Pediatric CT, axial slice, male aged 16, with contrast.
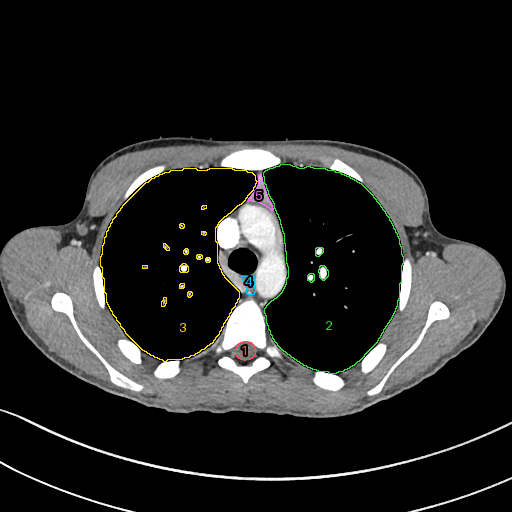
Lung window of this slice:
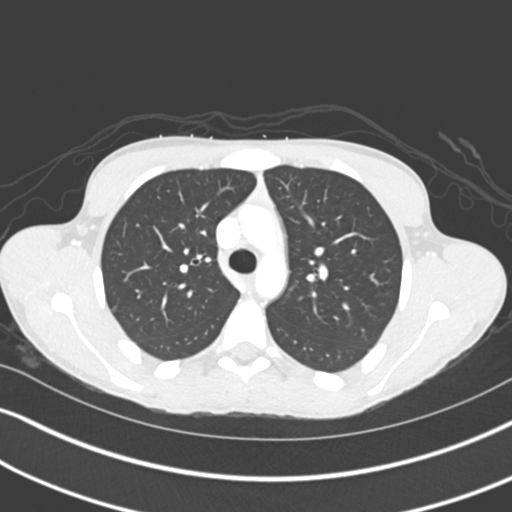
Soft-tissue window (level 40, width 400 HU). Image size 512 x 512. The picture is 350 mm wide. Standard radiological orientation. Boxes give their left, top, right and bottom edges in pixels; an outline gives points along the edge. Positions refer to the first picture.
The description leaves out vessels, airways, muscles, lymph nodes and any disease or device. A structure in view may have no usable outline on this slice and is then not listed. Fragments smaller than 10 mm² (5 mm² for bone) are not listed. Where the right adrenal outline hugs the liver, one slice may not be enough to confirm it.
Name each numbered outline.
1: spinal canal
2: left lung
3: right lung
4: esophagus
5: thymus
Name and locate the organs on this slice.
[{"structure": "spinal canal", "location": ["left=235, top=341, right=255, bottom=360"]},
{"structure": "right lung", "location": ["outline (183, 168) (246, 170) (252, 172) (257, 181) (245, 200) (215, 228) (217, 262) (224, 276) (239, 291) (235, 306) (212, 343) (189, 357) (163, 361) (142, 350) (112, 314) (106, 302) (100, 256) (106, 231) (122, 205) (151, 178) with a hole (183, 263) (188, 267) (186, 272) (179, 270)"]},
{"structure": "left lung", "location": ["outline (280, 164) (334, 170) (361, 183) (385, 211) (399, 238) (403, 263) (395, 311) (377, 342) (359, 361) (343, 371) (329, 373) (303, 365) (277, 345) (266, 323) (264, 308) (282, 291) (288, 276) (284, 234) (263, 176) (265, 170) with a hole (317, 247) (323, 249) (318, 256) (315, 254) with a hole (321, 265) (328, 271) (323, 280) (318, 271)"]},
{"structure": "thymus", "location": ["outline (259, 174) (261, 174) (265, 191) (273, 208) (272, 210) (257, 201) (248, 200) (248, 198) (258, 184)"]},
{"structure": "esophagus", "location": ["left=241, top=275, right=255, bottom=294"]},
{"structure": "bones", "location": ["outline (56, 293) (64, 293) (69, 296) (72, 302) (73, 317) (80, 333) (110, 366) (128, 379) (140, 385) (142, 387) (139, 390) (132, 389) (128, 386) (125, 387) (118, 385) (111, 380) (107, 368) (103, 362) (81, 339) (68, 315) (64, 312) (56, 311) (52, 307) (51, 299)", "left=93, top=267, right=104, bottom=307", "left=118, top=340, right=140, bottom=363", "outline (157, 167) (163, 168) (158, 173) (152, 175) (143, 181) (126, 196) (126, 192) (138, 177) (148, 170)", "left=154, top=361, right=179, bottom=378", "outline (224, 357) (230, 358) (238, 367) (250, 367) (260, 357) (265, 358) (269, 362) (269, 365) (252, 374) (245, 382) (238, 374) (222, 367) (218, 363) (219, 360)", "left=222, top=149, right=279, bottom=169", "left=222, top=300, right=265, bottom=349", "left=267, top=348, right=278, bottom=355", "left=314, top=372, right=343, bottom=390", "outline (335, 160) (339, 160) (351, 168) (361, 179) (360, 180) (340, 170) (333, 169) (331, 166)", "outline (379, 344) (383, 344) (385, 346) (384, 354) (372, 369) (368, 372) (364, 372) (362, 370) (362, 361)", "outline (435, 301) (439, 301) (445, 305) (449, 311) (449, 315) (444, 319) (434, 320) (426, 329) (417, 347) (391, 371) (381, 389) (377, 393) (369, 394) (368, 392) (384, 378) (393, 365) (414, 344) (419, 337) (426, 324) (430, 306)", "left=400, top=261, right=411, bottom=309"]},
{"structure": "skin surface", "location": ["outline (166, 137) (331, 140) (364, 146) (396, 159) (423, 186) (435, 227) (446, 236) (484, 249) (499, 264) (505, 289) (496, 314) (475, 341) (430, 376) (360, 411) (334, 417) (251, 411) (168, 411) (105, 391) (76, 377) (49, 359) (18, 324) (1, 292) (1, 247) (29, 228) (68, 222) (81, 209) (90, 179) (107, 157) (126, 146)"]}]